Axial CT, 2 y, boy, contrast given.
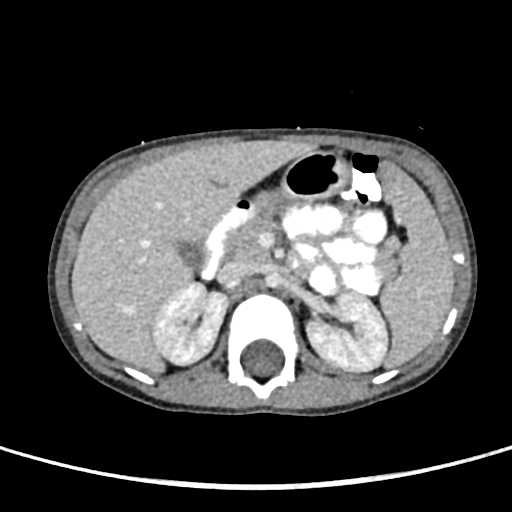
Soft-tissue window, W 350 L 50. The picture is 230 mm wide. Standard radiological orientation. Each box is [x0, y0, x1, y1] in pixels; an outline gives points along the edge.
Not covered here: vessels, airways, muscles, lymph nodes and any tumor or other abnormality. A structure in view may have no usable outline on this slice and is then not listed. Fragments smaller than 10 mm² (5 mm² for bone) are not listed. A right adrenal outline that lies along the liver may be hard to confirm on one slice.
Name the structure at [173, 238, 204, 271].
Gallbladder.
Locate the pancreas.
At [225, 216, 273, 263]; [374, 236, 400, 282].
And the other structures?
Spinal canal: [242, 341, 281, 374]
Liver: outline 254,141 300,142 315,147 283,163 241,191 202,237 179,236 172,241 174,256 192,274 192,278 161,302 150,323 150,337 164,364 162,370 134,365 105,351 85,328 73,294 73,272 80,240 97,205 119,181 156,160 199,148
Spleen: outline 384,160 408,175 429,201 447,241 454,272 451,302 434,336 418,353 391,368 384,366 392,336 380,304 380,294 401,274 400,251 408,242 408,231 396,223 393,208 384,199 382,184 377,177 380,163
Stomach: outline 316,151 334,152 347,163 350,171 349,179 339,193 324,199 289,199 268,207 261,207 254,202 258,193 275,188 281,182 286,170 295,161
Duodenum: outline 240,198 251,200 259,211 252,219 234,229 229,234 225,243 223,258 216,274 211,279 203,279 201,277 201,271 205,261 204,242 221,215 231,204
Small intestine: outline 288,201 332,204 344,209 374,206 383,213 388,231 372,258 380,280 379,290 374,296 353,290 323,295 308,283 305,272 296,272 287,265 289,242 278,222 276,210
Large intestine: [340, 149, 381, 205]
Right kidney: outline 192,282 203,285 207,292 217,291 224,294 227,305 209,351 192,363 177,364 159,351 153,338 153,322 162,304 178,289
Left kidney: outline 344,292 356,292 366,297 377,309 385,325 387,332 385,356 378,366 368,371 349,371 330,364 313,348 307,334 306,324 316,320 342,328 356,338 353,324 350,321 340,320 333,311 335,298
Bones: [126, 368, 152, 383]; outline 257,295 271,296 287,308 297,347 293,359 293,380 289,380 284,386 276,386 265,398 258,397 249,386 239,385 229,380 228,341 232,317 241,303 with a hole 260,337 275,342 284,351 286,357 281,373 264,386 245,377 239,364 239,355 243,347; [373, 370, 396, 383]; [443, 309, 456, 333]
Skin surface: outline 286,127 350,129 404,138 430,153 449,174 469,217 475,243 477,283 467,328 446,363 431,378 408,392 361,409 321,417 170,412 131,399 88,374 62,342 48,297 48,260 52,239 60,215 80,182 111,155 149,140 211,130